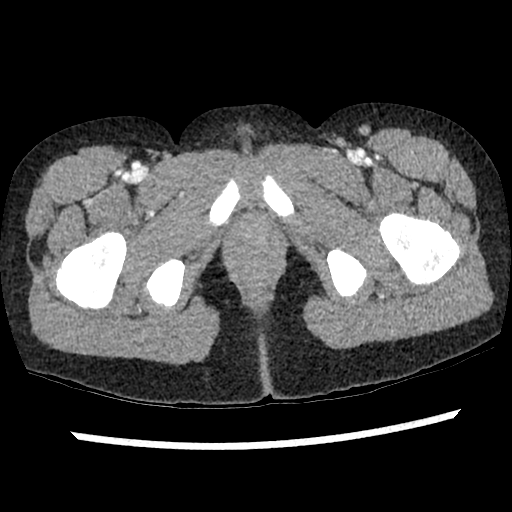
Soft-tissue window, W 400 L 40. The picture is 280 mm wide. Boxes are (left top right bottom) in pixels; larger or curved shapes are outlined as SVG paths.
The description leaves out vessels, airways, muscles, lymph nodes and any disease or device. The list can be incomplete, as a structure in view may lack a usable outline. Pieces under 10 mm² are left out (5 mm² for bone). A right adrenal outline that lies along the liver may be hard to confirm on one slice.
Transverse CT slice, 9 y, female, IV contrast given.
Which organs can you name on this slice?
Right proximal femur and left proximal femur.
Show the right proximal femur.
Outline M110 232L122 236L126 251L109 302L98 308L79 306L56 286L60 265L74 249Z.
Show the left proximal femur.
Outline M391 214H401L416 220L433 222L451 235L457 245L458 255L451 266L436 280L419 285L406 276L380 234L382 220Z.
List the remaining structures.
- Other bones: outline M171 259L179 260L184 265V274L182 279V287L176 302L171 306H166L162 303L159 304L152 299L146 287V284L156 268Z; outline M231 180L235 182L238 188L239 198L226 220L217 225L210 221L209 214L211 206Z; outline M267 176H270L289 198L293 206L292 213L285 216L279 215L266 202L263 196L264 193L262 183Z; outline M334 249H338L355 258L366 271V275L362 284L350 296L341 295L333 284L328 267L327 255Z
- Skin surface: outline M372 102L421 108L455 122L480 144L494 166L510 219V293L500 325L486 343L400 381L305 399H268L226 408L134 403L63 379L40 375L26 365L1 299V213L16 169L38 143L64 128L113 116L142 117L177 131L201 114L227 106L272 104L317 122L342 108Z